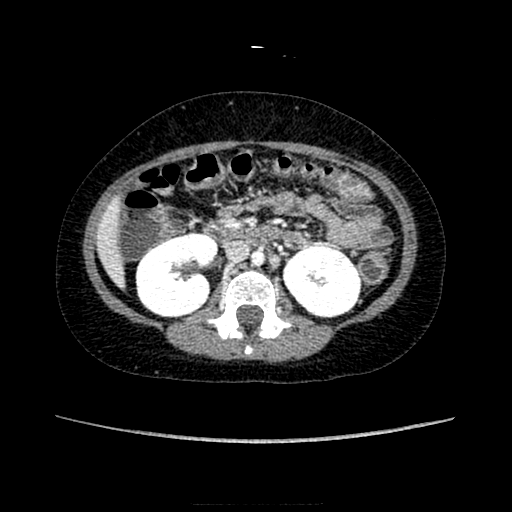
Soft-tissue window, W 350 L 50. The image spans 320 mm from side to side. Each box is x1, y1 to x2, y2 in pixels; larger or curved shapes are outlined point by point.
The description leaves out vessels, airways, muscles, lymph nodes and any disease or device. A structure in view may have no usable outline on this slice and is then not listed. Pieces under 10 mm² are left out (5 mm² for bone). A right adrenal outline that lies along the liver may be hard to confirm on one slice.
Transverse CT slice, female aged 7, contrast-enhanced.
Outlined structures:
| Label | Position |
|---|---|
| Spinal canal | outline [244, 306, 254, 306, 260, 310, 261, 319, 258, 324, 246, 327, 240, 323, 237, 318, 236, 312, 239, 308] |
| Liver | outline [116, 195, 118, 196, 116, 238, 125, 284, 123, 289, 120, 288, 108, 275, 102, 263, 97, 246, 98, 224, 108, 204] |
| Duodenum | outline [221, 226, 227, 228, 268, 226, 279, 229, 281, 231, 281, 234, 277, 237, 247, 237, 219, 241, 212, 236, 212, 232, 215, 228] |
| Small intestine | outline [166, 163, 177, 163, 181, 167, 181, 174, 179, 180, 171, 195, 161, 195, 151, 189, 142, 186, 136, 181, 137, 176, 145, 170]; outline [281, 191, 290, 191, 303, 198, 314, 193, 351, 204, 378, 206, 383, 212, 385, 223, 391, 229, 393, 239, 385, 247, 351, 248, 329, 241, 326, 226, 313, 216, 280, 215, 270, 212, 265, 207, 224, 217, 216, 213, 222, 207]; outline [284, 230, 290, 230, 302, 235, 306, 239, 306, 242, 304, 244, 300, 244, 286, 241, 282, 236] |
| Large intestine | outline [133, 187, 149, 190, 159, 197, 167, 210, 172, 232, 166, 239, 147, 250, 137, 261, 127, 262, 123, 259, 119, 248, 119, 218, 123, 196]; outline [251, 148, 255, 151, 256, 171, 248, 181, 242, 182, 229, 175, 219, 185, 197, 191, 189, 191, 184, 186, 184, 173, 194, 162, 196, 155, 204, 152, 214, 152, 223, 164, 226, 165, 235, 152]; outline [281, 153, 318, 163, 333, 164, 352, 172, 359, 176, 370, 188, 373, 193, 372, 200, 365, 203, 350, 201, 325, 188, 316, 180, 306, 178, 297, 171, 290, 173, 286, 177, 274, 175, 272, 172, 272, 162]; outline [374, 250, 381, 250, 388, 255, 388, 271, 384, 280, 380, 283, 375, 285, 368, 285, 362, 279, 358, 271, 357, 265, 360, 258, 365, 253] |
| Right kidney | outline [193, 233, 211, 237, 216, 245, 214, 255, 208, 263, 193, 267, 196, 273, 206, 278, 207, 295, 203, 303, 189, 313, 177, 316, 154, 313, 138, 295, 138, 264, 150, 250, 163, 242] |
| Left kidney | outline [319, 245, 341, 251, 354, 265, 360, 279, 359, 293, 354, 305, 344, 313, 331, 317, 309, 312, 289, 291, 283, 279, 286, 264, 297, 252] |
| Bones | outline [249, 271, 257, 272, 269, 280, 274, 289, 276, 315, 282, 321, 287, 322, 289, 326, 284, 327, 273, 338, 262, 337, 260, 332, 264, 315, 263, 310, 257, 304, 243, 303, 237, 307, 235, 314, 238, 322, 236, 330, 241, 333, 241, 337, 230, 337, 229, 335, 223, 339, 218, 333, 217, 326, 209, 320, 218, 318, 225, 311, 226, 295, 230, 282] |
| Skin surface | outline [234, 90, 300, 96, 347, 114, 386, 141, 411, 166, 431, 195, 445, 238, 445, 269, 439, 305, 420, 339, 385, 367, 360, 375, 296, 384, 153, 379, 124, 373, 104, 364, 84, 349, 68, 328, 56, 294, 56, 249, 64, 214, 80, 183, 113, 146, 154, 114, 189, 98] |